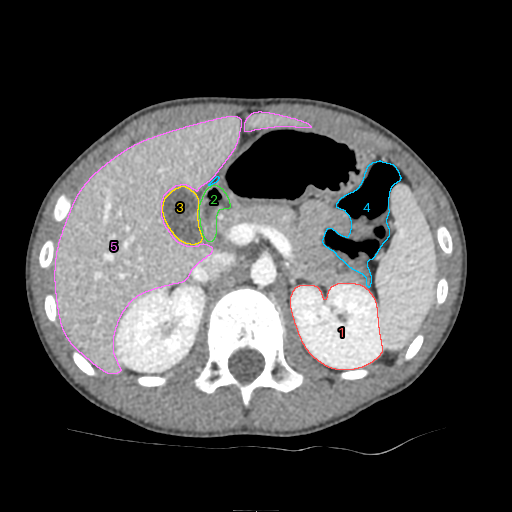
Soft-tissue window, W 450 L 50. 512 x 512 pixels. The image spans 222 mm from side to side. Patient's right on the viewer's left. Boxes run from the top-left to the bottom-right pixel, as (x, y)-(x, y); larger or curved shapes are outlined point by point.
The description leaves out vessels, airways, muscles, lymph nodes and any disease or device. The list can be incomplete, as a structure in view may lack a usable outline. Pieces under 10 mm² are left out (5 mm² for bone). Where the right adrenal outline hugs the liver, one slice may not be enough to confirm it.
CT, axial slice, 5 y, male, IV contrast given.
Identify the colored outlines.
1: left kidney
2: duodenum
3: gallbladder
4: large intestine
5: liver
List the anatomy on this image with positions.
Liver: outline (226, 116) (239, 117) (241, 127) (235, 148) (222, 166) (197, 191) (185, 184) (176, 185) (161, 202) (163, 222) (178, 242) (187, 246) (207, 244) (212, 251) (184, 281) (146, 291) (128, 304) (113, 336) (113, 352) (121, 370) (107, 373) (70, 343) (58, 314) (55, 258) (72, 204) (89, 178) (127, 148) (172, 130); outline (258, 111) (269, 112) (295, 118) (308, 123) (311, 127) (275, 126) (255, 129) (251, 131) (244, 131) (244, 122) (246, 118) (251, 113)
Right kidney: outline (184, 284) (199, 286) (205, 295) (199, 329) (189, 351) (176, 365) (162, 372) (144, 373) (124, 366) (116, 353) (116, 335) (126, 310) (141, 296)
Gallbladder: (162, 186)-(202, 244)
Duodenum: (199, 185)-(230, 241)
Large intestine: (208, 176)-(219, 185); outline (379, 160) (393, 164) (401, 178) (389, 192) (389, 212) (386, 219) (389, 236) (375, 256) (367, 262) (371, 275) (368, 287) (366, 278) (326, 247) (322, 239) (327, 228) (348, 236) (351, 228) (350, 218) (344, 210) (336, 207) (336, 203) (341, 197) (355, 190) (361, 183) (367, 166)
Pancreas: (218, 204)-(296, 236); (335, 272)-(364, 283)
Stomach: outline (286, 127) (321, 132) (352, 144) (364, 159) (359, 183) (344, 193) (310, 193) (297, 202) (241, 202) (233, 199) (220, 183) (225, 167) (258, 134)
Spinal canal: (228, 349)-(263, 382)
Left kidney: outline (337, 283) (364, 286) (374, 297) (377, 307) (382, 352) (372, 362) (354, 369) (331, 368) (314, 358) (301, 341) (290, 308) (290, 296) (295, 287) (317, 286) (325, 299) (330, 287)
Small intestine: outline (311, 198) (339, 210) (349, 220) (346, 234) (339, 232) (332, 225) (327, 225) (321, 233) (321, 245) (347, 268) (336, 274) (328, 286) (310, 279) (299, 278) (292, 272) (294, 251) (291, 240) (296, 235) (300, 207)
Spleen: outline (398, 183) (408, 187) (425, 218) (433, 239) (436, 273) (431, 303) (418, 330) (403, 347) (387, 349) (381, 332) (376, 276) (396, 232) (390, 195)
Bones: (39, 241)-(53, 267); (44, 295)-(56, 321); (54, 196)-(70, 221); (73, 352)-(94, 375); (138, 376)-(165, 386); outline (245, 288) (260, 292) (274, 303) (276, 309) (279, 308) (284, 329) (283, 357) (288, 366) (302, 376) (302, 382) (287, 392) (272, 387) (255, 387) (247, 404) (240, 387) (249, 385) (265, 365) (263, 355) (253, 347) (238, 347) (227, 359) (228, 370) (238, 385) (218, 386) (208, 393) (195, 381) (210, 356) (208, 330) (212, 310) (226, 294); (341, 369)-(367, 379); (405, 335)-(423, 359); (436, 279)-(447, 303); (437, 227)-(452, 253)
Skin surface: outline (206, 96) (302, 98) (358, 112) (406, 144) (438, 178) (457, 211) (465, 241) (466, 277) (457, 316) (442, 346) (406, 387) (326, 429) (293, 437) (213, 438) (177, 437) (144, 429) (106, 411) (77, 391) (56, 368) (36, 330) (26, 292) (26, 256) (36, 216) (56, 180) (90, 145) (135, 112) (160, 102)